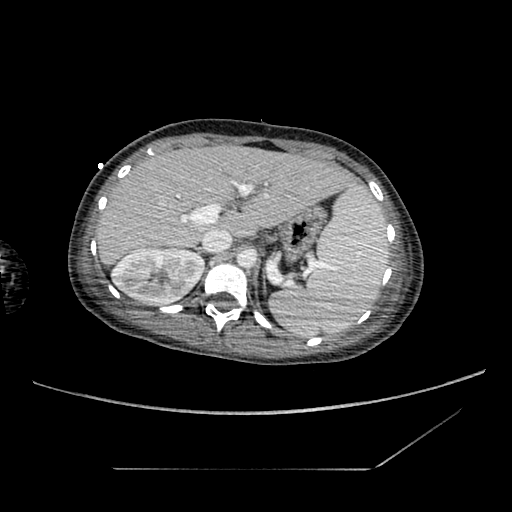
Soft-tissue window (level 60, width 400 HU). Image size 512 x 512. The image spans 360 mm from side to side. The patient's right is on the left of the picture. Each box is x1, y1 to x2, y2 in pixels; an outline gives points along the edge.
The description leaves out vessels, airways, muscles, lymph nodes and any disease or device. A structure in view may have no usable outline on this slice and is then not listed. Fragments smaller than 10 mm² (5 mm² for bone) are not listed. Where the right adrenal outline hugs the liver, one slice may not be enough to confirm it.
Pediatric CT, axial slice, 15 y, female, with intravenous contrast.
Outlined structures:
| Structure | Location |
|---|---|
| Liver | outline [224, 145, 309, 158, 346, 172, 354, 181, 282, 222, 258, 229, 248, 237, 238, 237, 224, 228, 212, 228, 194, 247, 141, 245, 111, 265, 101, 260, 98, 251, 100, 220, 114, 190, 131, 171, 146, 160, 166, 152] |
| Right kidney | outline [150, 247, 188, 250, 197, 253, 203, 259, 204, 266, 200, 277, 190, 290, 176, 301, 164, 305, 143, 303, 120, 290, 112, 280, 112, 270, 124, 256, 135, 250] |
| Right adrenal gland | x1=198 y1=250 x2=207 y2=253 |
| Spinal canal | x1=214 y1=294 x2=235 y2=310 |
| Left adrenal gland | x1=262 y1=269 x2=266 y2=296 |
| Spleen | outline [358, 183, 363, 184, 375, 200, 385, 225, 388, 255, 377, 293, 367, 309, 339, 332, 323, 332, 314, 336, 291, 333, 274, 318, 268, 297, 275, 291, 298, 289, 305, 285, 317, 267, 318, 242, 330, 220, 334, 202] |
| Stomach | outline [316, 205, 319, 205, 326, 210, 327, 218, 325, 223, 309, 247, 292, 264, 287, 265, 280, 242, 280, 229, 287, 221] |
| Skeleton | x1=91 y1=240 x2=96 y2=254; x1=98 y1=197 x2=106 y2=209; x1=109 y1=286 x2=119 y2=297; x1=118 y1=165 x2=130 y2=177; x1=147 y1=149 x2=153 y2=155; x1=160 y1=305 x2=181 y2=313; outline [220, 264, 229, 264, 242, 271, 246, 280, 246, 303, 239, 312, 237, 319, 229, 319, 218, 330, 214, 318, 206, 312, 206, 307, 208, 304, 212, 304, 221, 313, 228, 312, 234, 308, 239, 309, 242, 307, 237, 298, 227, 290, 217, 291, 214, 293, 206, 292, 206, 277, 214, 267]; x1=255 y1=312 x2=271 y2=328; x1=308 y1=337 x2=321 y2=345; x1=358 y1=310 x2=369 y2=323; x1=369 y1=182 x2=382 y2=200; x1=382 y1=268 x2=391 y2=283; x1=387 y1=225 x2=395 y2=241 |
| Outer skin contour | x1=1 y1=242 x2=28 y2=308; outline [201, 118, 265, 122, 315, 130, 354, 146, 381, 169, 411, 218, 423, 258, 419, 295, 392, 335, 366, 353, 345, 361, 260, 365, 171, 349, 127, 335, 101, 321, 81, 303, 70, 281, 68, 248, 76, 212, 97, 170, 144, 134, 175, 122] |